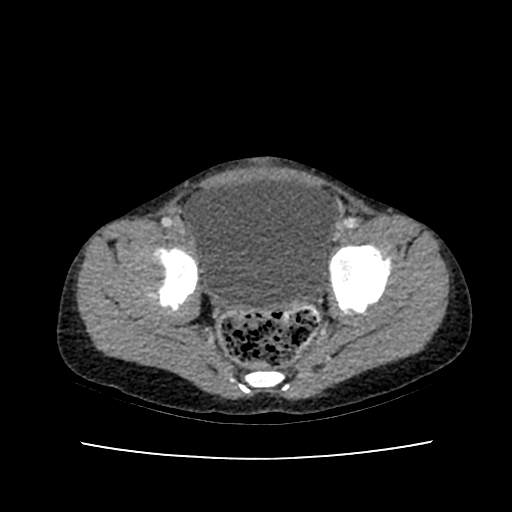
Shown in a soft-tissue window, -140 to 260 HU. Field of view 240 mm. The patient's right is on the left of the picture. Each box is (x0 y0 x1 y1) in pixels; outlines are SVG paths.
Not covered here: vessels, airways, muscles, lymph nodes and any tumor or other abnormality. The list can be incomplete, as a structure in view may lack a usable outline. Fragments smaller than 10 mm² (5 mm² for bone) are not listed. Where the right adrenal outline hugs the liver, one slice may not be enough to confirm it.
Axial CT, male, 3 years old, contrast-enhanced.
Anatomy:
Urinary bladder: outline M257 177L281 178L322 187L335 204L337 220L327 249L322 292L316 300L243 308L220 303L206 289L196 246L183 218L184 206L193 194L207 186Z
Rectum: outline M306 304L316 308L320 326L303 355L292 366L271 370L247 368L233 362L222 352L215 334V323L221 313Z
Skeleton: (155 248 197 309); (239 384 249 392); (245 371 283 387); outline M364 245H370L378 250L383 260L389 259V274L384 289L376 301L369 303L362 312H357L351 308L345 312L338 305L333 290L330 263L335 254L343 247Z
Outer skin contour: outline M254 156L286 158L321 170L421 222L444 242L463 274L471 303L467 341L450 363L400 389L352 405L302 415L251 416L195 413L163 407L88 381L70 369L58 346V310L66 276L85 242L108 222L202 170L222 162Z